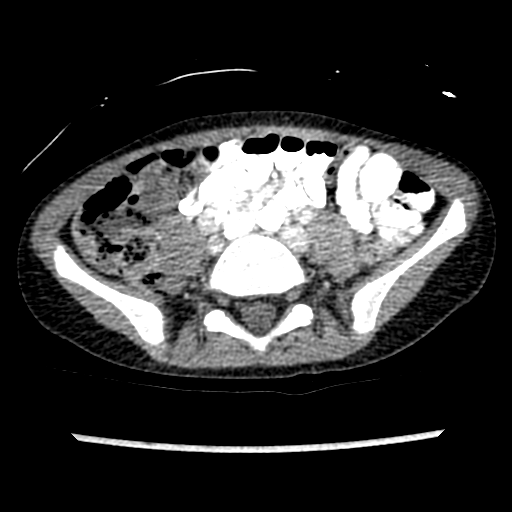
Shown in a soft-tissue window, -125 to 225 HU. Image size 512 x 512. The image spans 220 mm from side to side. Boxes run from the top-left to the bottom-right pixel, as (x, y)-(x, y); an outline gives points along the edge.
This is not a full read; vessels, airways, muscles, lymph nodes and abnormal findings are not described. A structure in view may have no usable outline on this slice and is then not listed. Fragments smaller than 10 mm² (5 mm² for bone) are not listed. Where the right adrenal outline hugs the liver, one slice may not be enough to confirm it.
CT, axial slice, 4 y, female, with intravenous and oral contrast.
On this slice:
| Organ or tissue | Where |
|---|---|
| Small bowel | outline (268, 133) (308, 136) (338, 145) (322, 172) (325, 205) (317, 207) (301, 203) (295, 206) (277, 230) (257, 227) (235, 237) (223, 231) (200, 233) (176, 211) (151, 208) (145, 201) (141, 179) (126, 168) (130, 161) (162, 148); outline (357, 144) (372, 146) (395, 157) (435, 188) (435, 202) (423, 214) (424, 228) (406, 246) (391, 238) (357, 232) (336, 205) (340, 172) |
| Large bowel | outline (123, 170) (139, 179) (144, 205) (167, 224) (161, 250) (161, 270) (153, 281) (142, 285) (122, 283) (90, 267) (71, 237) (72, 219) (81, 203) (102, 183); outline (344, 145) (350, 146) (351, 152) (339, 168) (335, 186) (328, 187) (324, 180) (326, 169) (336, 156) (340, 148); (360, 239)-(396, 267) |
| Bone | outline (58, 246) (63, 248) (80, 269) (95, 280) (122, 294) (153, 304) (162, 316) (163, 339) (156, 344) (146, 341) (130, 320) (113, 303) (83, 285) (60, 275) (54, 259) (54, 252); outline (298, 304) (304, 304) (311, 309) (312, 317) (309, 321) (310, 322) (306, 325) (298, 326) (289, 331) (272, 336) (262, 350) (255, 348) (243, 338) (231, 336) (222, 331) (210, 331) (204, 323) (204, 319) (208, 313) (213, 310) (220, 310) (234, 325) (238, 326) (246, 333) (255, 338) (262, 338) (268, 336) (276, 329) (287, 317) (292, 308); outline (242, 235) (266, 236) (282, 243) (296, 259) (304, 280) (281, 292) (246, 295) (233, 295) (212, 287) (210, 280) (218, 260); outline (456, 199) (463, 205) (465, 222) (463, 230) (436, 246) (400, 274) (381, 301) (373, 328) (366, 332) (358, 332) (353, 327) (355, 319) (352, 301) (355, 294) (366, 284) (395, 269) (423, 247) (442, 224) |
| Body surface (skin) | outline (254, 110) (303, 111) (330, 116) (436, 149) (468, 167) (485, 189) (495, 221) (493, 260) (476, 295) (423, 338) (387, 359) (349, 371) (280, 380) (214, 381) (141, 373) (99, 359) (46, 329) (26, 304) (17, 269) (20, 237) (38, 203) (85, 166) (160, 128) (202, 115) |